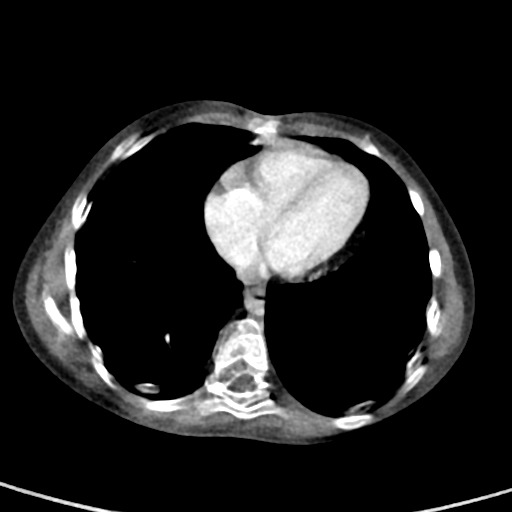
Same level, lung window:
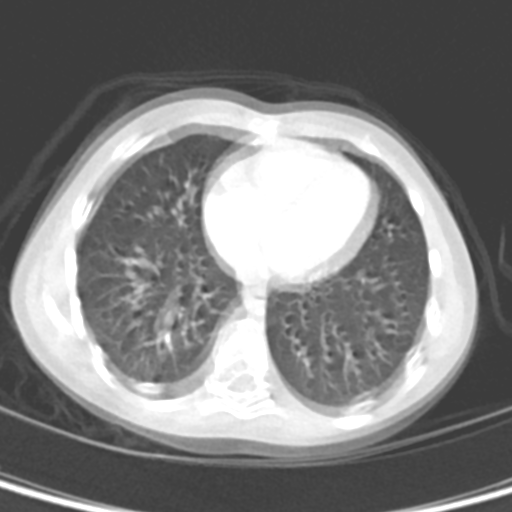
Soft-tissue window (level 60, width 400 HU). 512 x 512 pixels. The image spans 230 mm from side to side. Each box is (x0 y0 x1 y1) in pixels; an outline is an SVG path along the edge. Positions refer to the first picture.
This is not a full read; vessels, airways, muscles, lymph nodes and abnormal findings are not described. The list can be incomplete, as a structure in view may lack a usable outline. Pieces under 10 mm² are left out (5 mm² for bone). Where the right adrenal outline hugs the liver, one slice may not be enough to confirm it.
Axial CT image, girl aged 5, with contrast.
Structures:
| Label | Position |
|---|---|
| Right lung | outline M189 124L220 126L244 133L240 141L245 146L217 168L202 201L205 236L218 263L240 283L241 303L216 332L211 351L194 374V381L188 387L179 388L173 396L161 397L163 386L160 383L133 379L124 382L107 367L106 355L84 323L76 291V240L92 211V193L125 161L152 141Z |
| Heart | outline M279 139L309 142L346 158L368 176L376 192L370 225L353 254L331 273L304 283H270L237 272L214 247L205 222L204 197L214 173L236 153Z |
| Esophagus | (248 291 264 306) |
| Left lung | outline M324 139L351 144L384 164L397 177L421 223L429 265V296L423 311V329L419 340L405 355L401 373L379 396L358 400L359 395L352 403L341 407L316 405L296 396L282 380L266 339V298L270 290L309 286L335 273L356 254L374 222L376 195L370 179L339 152L317 141Z |
| Bones | outline M73 296L78 301V309L81 316V325L83 333L80 336L73 328L68 333L63 331L52 320L46 311L44 304V301L48 297L51 298L61 316L71 325L72 310L70 300Z; (65 250 75 288); (72 197 90 227); (93 348 108 382); (113 136 148 158); (146 400 179 411); outline M247 318L257 322L261 328L267 365L261 377L267 384L264 399L271 401L279 410L276 413L246 418L238 417L229 411H211L201 407L205 401L220 397L209 391L207 384L213 382L226 384L225 387L234 393L252 392L256 388L253 375L257 370L241 357L216 373V356L222 333L231 323Z; (255 122 275 137); (335 416 368 427); (362 143 377 153); (408 368 423 383); (410 191 423 214); (427 301 439 333); (430 250 440 275) |
| Skin surface | outline M189 100H220L268 113L318 111L350 116L386 133L421 168L461 237L471 266L475 292L473 324L466 347L448 374L423 398L369 432L329 443L282 445L236 438L190 437L153 430L114 415L73 391L34 355L18 326L12 292L19 263L38 227L89 158L112 135L152 110Z |